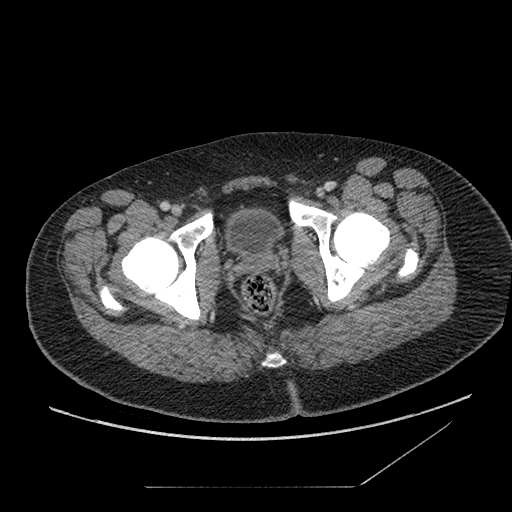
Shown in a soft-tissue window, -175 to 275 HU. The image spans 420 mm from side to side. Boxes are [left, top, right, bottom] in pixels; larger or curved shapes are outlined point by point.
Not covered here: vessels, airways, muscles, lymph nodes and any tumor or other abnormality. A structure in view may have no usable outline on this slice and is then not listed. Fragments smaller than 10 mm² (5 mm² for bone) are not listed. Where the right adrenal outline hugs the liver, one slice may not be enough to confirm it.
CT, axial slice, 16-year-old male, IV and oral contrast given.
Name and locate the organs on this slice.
Bladder: [226, 207, 282, 258]; area 15.8 cm²
Rectum: [241, 272, 276, 317]; area 8.6 cm²
Prostate gland: [241, 259, 273, 274]; area 2.4 cm²
Upper right femur: outline 105,289 122,305 120,309 114,310 101,300 100,296; [122, 237, 178, 293]; area 17.4 cm²
Head of the left femur: [334, 213, 389, 267]; [399, 248, 417, 276]; area 18.0 cm²
Remaining bones: outline 206,214 211,216 212,229 208,236 198,242 193,254 195,261 195,296 199,307 199,316 196,319 191,319 158,299 154,294 168,287 176,275 186,267 184,256 178,244 171,238 172,234; [269, 354, 278, 358]; outline 293,201 332,214 334,218 329,227 332,236 329,240 331,255 338,255 347,263 363,269 362,275 354,283 349,292 340,299 333,301 328,297 328,281 320,255 318,235 311,226 300,226 293,220 290,214 290,203
Body surface (skin): outline 283,131 339,134 398,144 434,156 464,176 486,198 510,231 510,290 496,333 445,373 398,395 349,411 294,417 275,423 229,425 135,409 100,396 58,370 34,340 26,311 28,258 38,233 51,214 87,186 151,158 237,134